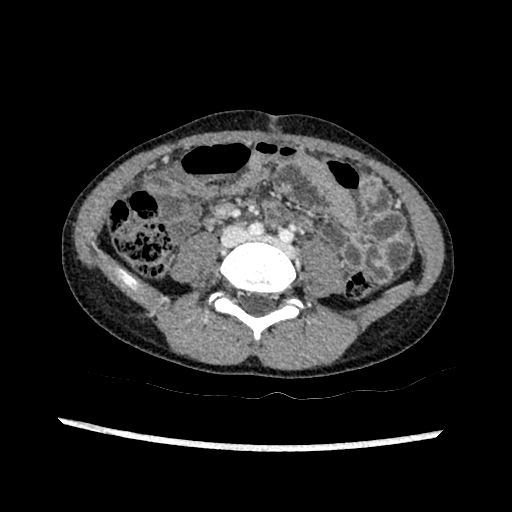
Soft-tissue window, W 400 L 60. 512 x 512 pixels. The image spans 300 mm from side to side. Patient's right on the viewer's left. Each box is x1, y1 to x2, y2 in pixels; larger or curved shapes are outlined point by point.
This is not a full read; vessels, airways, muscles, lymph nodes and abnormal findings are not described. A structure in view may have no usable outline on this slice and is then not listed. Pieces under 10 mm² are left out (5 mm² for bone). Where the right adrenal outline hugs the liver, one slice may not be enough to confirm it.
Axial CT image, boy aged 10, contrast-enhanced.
Structures:
The large intestine is at outline [139, 188, 149, 190, 155, 196, 159, 205, 159, 216, 169, 228, 174, 241, 174, 246, 166, 258, 167, 268, 158, 278, 146, 277, 135, 272, 117, 253, 108, 230, 107, 217, 112, 201]; x1=344 y1=269 x2=376 y2=300; 17.1 cm². Small intestine at outline [259, 140, 298, 147, 317, 159, 338, 158, 378, 178, 392, 196, 391, 207, 405, 217, 404, 230, 413, 243, 407, 265, 395, 269, 391, 279, 380, 284, 363, 268, 348, 264, 310, 229, 291, 221, 268, 223, 262, 207, 267, 199, 276, 199, 289, 210, 301, 212, 315, 228, 333, 217, 285, 197, 268, 178, 247, 186, 239, 194, 217, 193, 202, 201, 199, 228, 177, 243, 161, 216, 157, 196, 144, 183, 147, 174, 167, 168, 188, 149, 200, 144, 238, 141, 252, 145]; outline [230, 202, 235, 206, 223, 218, 218, 219, 212, 224, 205, 224, 202, 222, 204, 219, 208, 218, 212, 214, 214, 206]; 63.9 cm². Bones: x1=120 y1=270 x2=136 y2=288; outline [222, 297, 227, 298, 247, 314, 255, 318, 265, 316, 276, 310, 281, 309, 291, 299, 299, 300, 303, 306, 299, 308, 298, 313, 294, 317, 277, 321, 264, 328, 260, 332, 259, 338, 256, 339, 254, 337, 253, 330, 247, 324, 234, 315, 216, 309, 214, 303, 216, 300]; outline [254, 241, 281, 249, 288, 256, 295, 271, 295, 277, 282, 290, 276, 292, 250, 291, 235, 286, 220, 271, 220, 267, 228, 254, 239, 245]. Skin surface at outline [238, 109, 309, 115, 334, 123, 391, 159, 432, 201, 451, 237, 453, 276, 439, 316, 411, 346, 372, 365, 319, 377, 280, 379, 215, 374, 179, 365, 125, 343, 100, 326, 79, 304, 68, 285, 62, 263, 64, 223, 79, 194, 108, 165, 132, 148, 198, 118].